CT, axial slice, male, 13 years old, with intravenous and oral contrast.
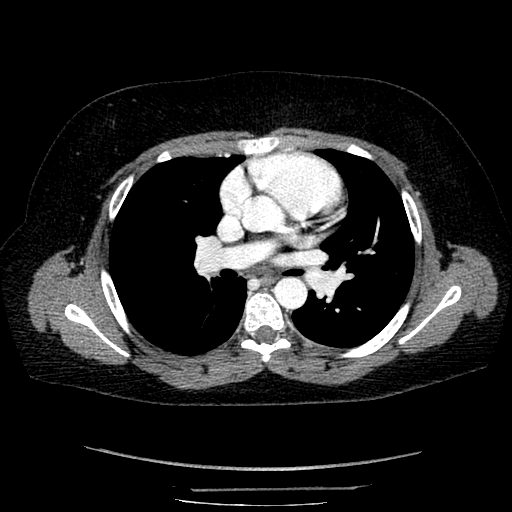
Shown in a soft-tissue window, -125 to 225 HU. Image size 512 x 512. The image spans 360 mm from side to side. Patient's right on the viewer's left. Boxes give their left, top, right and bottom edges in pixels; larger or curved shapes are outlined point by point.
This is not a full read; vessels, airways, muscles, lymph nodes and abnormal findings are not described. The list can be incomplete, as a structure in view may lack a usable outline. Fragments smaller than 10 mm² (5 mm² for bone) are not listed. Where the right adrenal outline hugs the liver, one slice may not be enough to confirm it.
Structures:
Vertebral canal: left=256, top=326, right=274, bottom=342. Right lung: outline (232, 156) (241, 159) (221, 178) (217, 187) (221, 216) (209, 234) (197, 233) (193, 237) (192, 265) (195, 273) (207, 282) (211, 296) (211, 309) (203, 320) (216, 309) (212, 279) (221, 278) (224, 270) (233, 271) (236, 278) (245, 281) (241, 315) (231, 334) (206, 351) (182, 353) (157, 345) (135, 327) (112, 278) (110, 242) (116, 217) (136, 183) (155, 166) (176, 158). Left lung at outline (320, 150) (344, 152) (372, 162) (397, 193) (413, 241) (413, 271) (399, 306) (374, 335) (348, 347) (328, 345) (307, 337) (292, 318) (294, 312) (305, 304) (310, 292) (318, 300) (330, 304) (340, 286) (356, 276) (348, 270) (345, 259) (332, 267) (329, 264) (330, 254) (321, 246) (344, 225) (350, 208) (350, 194) (338, 168) (320, 155) with a hole (378, 214) (378, 237) (381, 239) (374, 247) (377, 253) (357, 256) (355, 253) (359, 249) (371, 243). Heart: outline (284, 150) (307, 152) (330, 163) (345, 187) (346, 209) (337, 228) (308, 253) (286, 261) (263, 261) (246, 253) (236, 241) (221, 204) (220, 186) (243, 161). The esophagus is at left=259, top=275, right=276, bottom=285. Bone: outline (69, 304) (74, 304) (81, 309) (91, 320) (96, 328) (108, 340) (128, 355) (125, 356) (116, 351) (88, 326) (69, 319) (65, 314) (65, 309); outline (103, 272) (107, 274) (113, 284) (113, 287) (123, 310) (127, 330) (124, 329) (116, 319) (107, 302) (103, 292) (101, 281); outline (130, 176) (133, 177) (131, 185) (113, 218) (110, 219) (110, 202) (112, 197) (119, 186); left=158, top=152, right=169, bottom=160; left=240, top=138, right=279, bottom=153; outline (282, 338) (289, 342) (289, 346) (280, 347) (273, 350) (269, 353) (269, 358) (266, 361) (262, 358) (263, 355) (258, 351) (242, 347) (241, 345) (242, 342) (245, 340) (252, 340) (258, 345) (262, 343) (271, 345); left=245, top=294, right=283, bottom=332; outline (406, 305) (407, 312) (401, 325) (383, 345) (375, 351) (363, 356) (347, 357) (344, 355) (362, 346) (376, 336); left=348, top=145, right=369, bottom=157; outline (455, 285) (460, 288) (459, 298) (452, 304) (443, 307) (410, 338) (403, 343) (400, 343) (400, 339) (414, 330) (437, 307) (447, 291) (452, 286); outline (404, 191) (407, 192) (415, 204) (417, 214) (419, 217) (419, 222) (421, 226) (421, 238) (418, 242) (412, 231) (410, 221) (404, 205) (404, 201) (402, 198) (402, 193). The body surface (skin) is at outline (250, 70) (382, 80) (419, 94) (457, 129) (485, 170) (510, 226) (510, 294) (493, 349) (482, 367) (439, 383) (379, 399) (299, 405) (162, 405) (47, 383) (29, 372) (14, 338) (1, 294) (0, 245) (22, 221) (36, 173) (58, 133) (81, 108) (121, 88).